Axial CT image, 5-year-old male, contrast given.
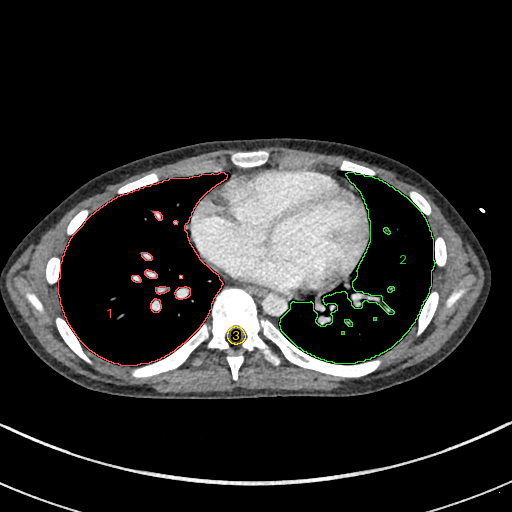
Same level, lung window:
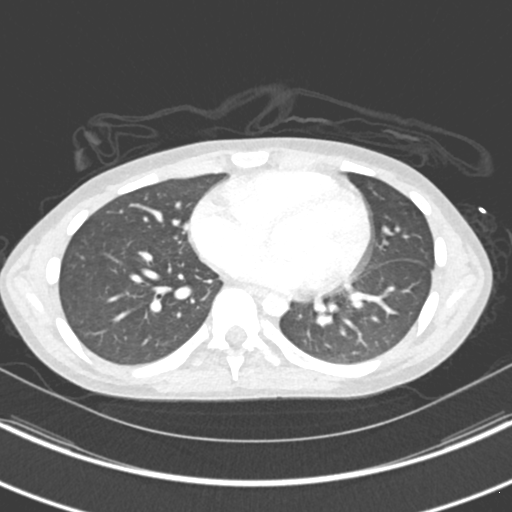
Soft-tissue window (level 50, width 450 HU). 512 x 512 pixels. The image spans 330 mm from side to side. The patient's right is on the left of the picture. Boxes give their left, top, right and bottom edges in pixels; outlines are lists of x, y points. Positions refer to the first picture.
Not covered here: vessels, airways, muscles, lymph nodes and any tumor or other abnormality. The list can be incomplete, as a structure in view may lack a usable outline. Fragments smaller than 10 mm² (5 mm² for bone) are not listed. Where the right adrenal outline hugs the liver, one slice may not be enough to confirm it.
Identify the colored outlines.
1: right lung
2: left lung
3: vertebral canal
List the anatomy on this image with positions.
[{"structure": "right lung", "location": ["outline (220, 172) (227, 174) (226, 179) (199, 200) (184, 226) (199, 258) (218, 274) (223, 283) (203, 323) (174, 351) (149, 363) (120, 365) (89, 350) (68, 324) (58, 294) (60, 263) (72, 235) (91, 214) (117, 196) (169, 178) with a hole (147, 269) (157, 276) (148, 277) (144, 273) with a hole (160, 286) (169, 289) (159, 294) (155, 288) with a hole (185, 286) (190, 289) (190, 294) (177, 298) (175, 291) with a hole (155, 298) (161, 305) (157, 312) (150, 307)"]},
{"structure": "heart", "location": ["outline (268, 169) (324, 172) (348, 183) (361, 198) (368, 224) (367, 242) (353, 268) (332, 287) (318, 292) (292, 293) (253, 285) (221, 273) (196, 249) (191, 236) (191, 220) (199, 203) (232, 178)"]},
{"structure": "vertebral canal", "location": ["left=227, top=326, right=245, bottom=344"]},
{"structure": "esophagus", "location": ["left=249, top=286, right=264, bottom=295"]},
{"structure": "left lung", "location": ["outline (347, 172) (382, 180) (421, 211) (433, 238) (435, 263) (429, 293) (415, 322) (399, 341) (370, 359) (334, 363) (297, 347) (281, 331) (279, 322) (292, 301) (311, 301) (317, 313) (315, 321) (321, 326) (329, 324) (332, 321) (330, 313) (337, 306) (334, 303) (326, 305) (322, 299) (341, 291) (347, 293) (355, 308) (360, 308) (367, 300) (376, 302) (389, 314) (394, 312) (380, 295) (355, 291) (352, 287) (370, 241) (370, 221) (364, 200) (345, 175)"]},
{"structure": "bone", "location": ["left=27, top=294, right=41, bottom=310", "left=45, top=258, right=59, bottom=283", "outline (58, 318) (66, 323) (89, 361) (80, 357) (65, 342) (56, 325) (56, 320)", "outline (83, 210) (87, 211) (86, 217) (81, 224) (72, 233) (69, 234) (67, 232) (67, 227) (69, 223) (78, 213)", "outline (153, 173) (157, 177) (156, 181) (142, 185) (129, 191) (122, 193) (118, 192) (118, 190) (126, 184) (134, 182)", "outline (204, 325) (207, 328) (207, 336) (190, 352) (185, 360) (177, 367) (145, 377) (137, 377) (133, 374) (136, 370) (163, 360) (174, 353) (192, 338)", "outline (227, 289) (243, 290) (252, 299) (259, 324) (257, 335) (266, 346) (265, 349) (279, 361) (277, 364) (268, 358) (269, 356) (263, 349) (257, 346) (254, 346) (250, 350) (245, 348) (242, 344) (247, 339) (247, 334) (241, 326) (236, 324) (230, 326) (224, 335) (224, 339) (228, 345) (226, 348) (221, 349) (208, 346) (214, 336) (212, 333) (214, 319) (212, 311) (218, 296)", "left=227, top=355, right=243, bottom=379", "left=232, top=152, right=267, bottom=167", "outline (262, 320) (268, 321) (292, 345) (317, 360) (344, 366) (358, 365) (373, 361) (378, 361) (379, 364) (369, 373) (357, 377) (335, 376) (314, 369) (304, 368) (290, 361) (284, 355) (281, 349) (265, 335) (264, 328) (261, 324)", "outline (344, 161) (369, 168) (374, 173) (366, 174) (357, 171) (342, 169) (341, 166)", "outline (411, 192) (418, 193) (429, 204) (430, 212) (428, 214) (422, 211) (413, 201) (410, 196)", "outline (433, 292) (437, 293) (438, 295) (438, 302) (434, 314) (424, 329) (420, 333) (418, 333) (420, 314) (426, 301)", "left=435, top=238, right=446, bottom=265", "left=447, top=290, right=462, bottom=306"]},
{"structure": "body surface (skin)", "location": ["outline (263, 138) (337, 142) (381, 154) (418, 173) (454, 208) (485, 254) (490, 286) (475, 322) (447, 356) (412, 379) (371, 393) (342, 397) (235, 399) (154, 399) (104, 393) (75, 383) (38, 356) (1, 303) (0, 272) (17, 246) (44, 218) (92, 179) (129, 162) (204, 142)"]}]